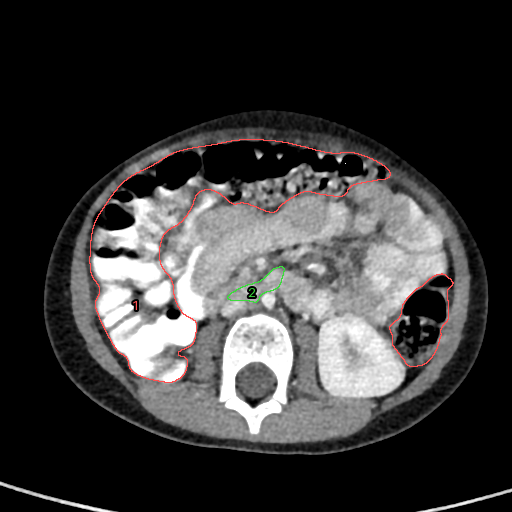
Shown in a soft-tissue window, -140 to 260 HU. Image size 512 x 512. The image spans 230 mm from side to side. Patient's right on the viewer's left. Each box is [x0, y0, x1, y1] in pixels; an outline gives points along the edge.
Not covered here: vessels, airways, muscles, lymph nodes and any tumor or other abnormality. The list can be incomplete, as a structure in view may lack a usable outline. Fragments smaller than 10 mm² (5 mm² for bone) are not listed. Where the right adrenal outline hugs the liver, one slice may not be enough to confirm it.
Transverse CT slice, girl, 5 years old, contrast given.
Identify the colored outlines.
1: large intestine
2: duodenum
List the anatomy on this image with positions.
Large intestine: outline 239,139 282,141 332,153 354,152 381,163 390,175 385,179 354,184 342,196 304,191 274,212 242,202 233,204 210,189 200,191 183,220 163,235 159,247 160,263 171,278 177,305 196,322 193,343 178,352 187,359 186,370 172,382 137,375 129,368 126,357 112,344 95,308 99,287 91,275 89,263 94,222 117,187 136,172 179,150; outline 441,273 453,282 447,290 448,319 440,330 439,342 432,357 422,365 409,366 392,345 389,326 399,317 406,298 429,278; 60.6 cm²
Small intestine: outline 373,182 382,182 398,194 413,198 428,216 440,224 447,263 444,272 433,273 412,288 402,300 398,312 389,317 383,327 377,328 366,318 349,311 332,313 317,323 306,312 295,312 286,304 280,288 287,271 332,292 339,292 347,282 348,269 344,262 314,242 295,243 256,256 257,279 226,293 218,309 202,319 196,319 181,308 174,280 162,262 161,247 166,234 185,221 202,192 216,194 231,206 246,205 276,214 282,206 304,193 343,198 352,187; 51.3 cm²
Duodenum: outline 279,266 282,266 284,268 279,286 273,290 263,293 256,302 248,300 230,300 227,298 227,296 231,292 247,284 259,281 273,268; 1.9 cm²
Left kidney: outline 342,313 353,314 368,322 402,361 405,369 403,380 393,390 374,397 341,397 330,393 323,386 318,369 320,330 327,318; 11.6 cm²
Bones: outline 257,314 277,320 287,330 292,361 285,388 285,403 280,404 279,412 270,413 262,419 257,433 251,433 246,419 239,412 226,407 225,402 220,401 220,395 226,338 240,318 with a hole 252,361 264,363 278,380 272,397 255,408 235,394 234,385 236,373
Skin surface: outline 255,109 285,109 321,116 357,129 387,145 447,196 478,245 487,279 487,317 477,356 464,379 444,402 414,425 391,437 356,449 321,455 258,453 181,443 142,429 98,405 72,382 54,354 44,320 45,277 56,238 78,201 111,170 156,142 197,123